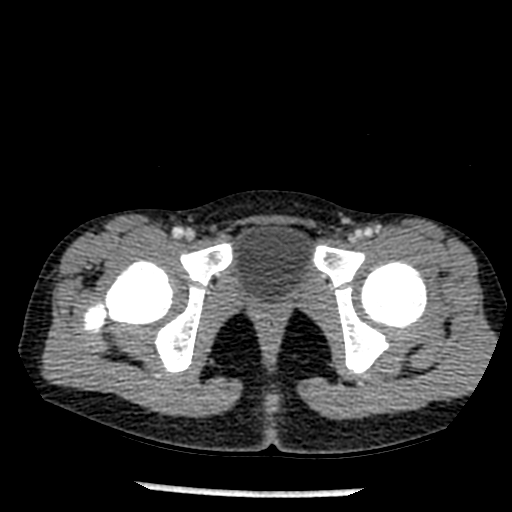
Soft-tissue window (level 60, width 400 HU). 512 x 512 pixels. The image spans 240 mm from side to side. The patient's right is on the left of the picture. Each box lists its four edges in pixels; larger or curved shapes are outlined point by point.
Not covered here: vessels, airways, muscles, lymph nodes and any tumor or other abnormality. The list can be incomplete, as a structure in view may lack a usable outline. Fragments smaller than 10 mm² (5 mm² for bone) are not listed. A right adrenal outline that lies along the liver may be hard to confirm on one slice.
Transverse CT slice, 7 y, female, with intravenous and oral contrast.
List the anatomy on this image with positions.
Right proximal femur at outline (137, 261) (153, 263) (165, 272) (172, 295) (167, 313) (160, 319) (145, 323) (108, 319) (97, 333) (88, 334) (82, 325) (83, 315) (105, 297) (121, 272). Urinary bladder at outline (262, 226) (300, 231) (310, 238) (315, 247) (308, 272) (294, 293) (282, 302) (269, 303) (250, 297) (234, 277) (234, 238) (250, 228). Rectum at outline (265, 314) (276, 314) (280, 319) (282, 328) (282, 333) (279, 339) (275, 343) (269, 345) (264, 343) (260, 336) (260, 318). Left femoral head at outline (396, 262) (414, 268) (421, 276) (426, 290) (426, 303) (423, 312) (414, 322) (403, 328) (396, 328) (371, 318) (361, 299) (362, 286) (369, 274) (382, 266). Other bones: outline (192, 286) (203, 289) (205, 292) (203, 294) (191, 362) (184, 370) (171, 372) (164, 366) (155, 341) (158, 332) (185, 310) (189, 299) (190, 287); outline (222, 243) (229, 244) (231, 248) (232, 258) (229, 264) (224, 269) (220, 270) (217, 273) (218, 274) (213, 273) (206, 285) (193, 280) (184, 268) (180, 257) (183, 254) (189, 254); outline (319, 245) (325, 245) (328, 247) (352, 252) (359, 252) (364, 255) (364, 260) (349, 281) (334, 287) (331, 278) (320, 270) (314, 263) (315, 251) (317, 246); outline (348, 287) (351, 288) (351, 302) (357, 317) (382, 334) (388, 344) (387, 348) (361, 373) (354, 372) (345, 364) (345, 343) (335, 291). Skin surface at outline (249, 190) (296, 191) (357, 210) (424, 216) (455, 228) (482, 250) (503, 291) (505, 310) (483, 372) (464, 403) (442, 428) (399, 445) (333, 456) (305, 456) (279, 451) (249, 454) (209, 452) (128, 435) (66, 411) (41, 393) (22, 357) (22, 326) (38, 275) (50, 253) (66, 235) (83, 223) (105, 214) (143, 208) (182, 209).